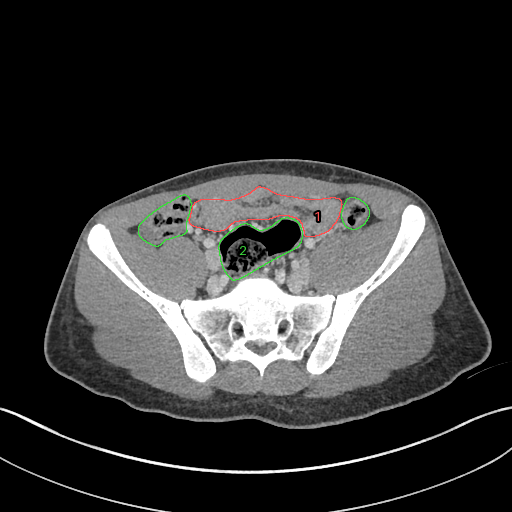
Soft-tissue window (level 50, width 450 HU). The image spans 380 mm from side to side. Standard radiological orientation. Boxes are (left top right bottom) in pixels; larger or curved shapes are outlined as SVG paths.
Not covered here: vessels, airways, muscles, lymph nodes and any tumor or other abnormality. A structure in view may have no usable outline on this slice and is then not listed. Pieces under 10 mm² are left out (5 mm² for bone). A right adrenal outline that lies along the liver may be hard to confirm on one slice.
Transverse CT slice, 15-year-old male, with contrast.
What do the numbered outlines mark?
1: small bowel
2: large bowel
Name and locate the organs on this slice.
[{"structure": "small bowel", "location": ["outline M258 186L277 194L305 199L339 198L342 204L339 216L328 231L315 236H305L300 221L288 215L235 221L220 231L203 229L189 223L194 202L200 199L230 200L243 196Z"]},
{"structure": "large bowel", "location": ["outline M183 194L187 195L191 202L186 222L187 231L182 235L166 239L158 246L152 245L143 240L138 234L139 224L160 206Z", "outline M285 217L292 218L299 223L302 230L299 245L247 275L232 280L224 271L220 261L218 249L220 240L240 224L247 223L262 230Z", "outline M349 197H355L360 199L367 205L369 209V216L367 220L363 225L356 229L346 227L341 218V211L343 205L346 199Z"]},
{"structure": "bone", "location": ["outline M409 205L417 206L425 218L422 232L404 260L363 299L346 328L333 363L319 374H312L306 365L322 329L313 336L299 359H275L264 368L262 375L247 360L221 359L204 336L193 329L211 356L215 372L203 382L190 377L184 366L181 346L158 311L128 287L89 248L87 241L90 230L96 224H102L132 273L150 291L178 305L185 299L217 298L229 293L243 280L262 277L289 295L330 294L335 298L361 285L382 264L399 231L402 214Z with a hole M283 319L288 321V328L285 334H278V325Z with a hole M235 321L242 325L244 332L241 336L231 330Z with a hole M264 337L277 344L266 354H256L244 345L249 340L260 342Z"]},
{"structure": "body surface (skin)", "location": ["outline M278 158L312 160L352 168L399 184L416 194L435 217L453 262L487 327L490 348L486 359L428 397L340 425L315 429H287L257 419L191 421L143 411L95 393L52 368L44 350L52 307L78 239L98 211L129 194L194 170L229 162Z"]}]